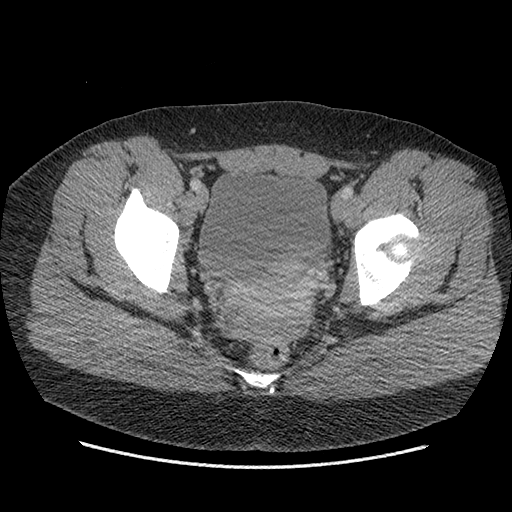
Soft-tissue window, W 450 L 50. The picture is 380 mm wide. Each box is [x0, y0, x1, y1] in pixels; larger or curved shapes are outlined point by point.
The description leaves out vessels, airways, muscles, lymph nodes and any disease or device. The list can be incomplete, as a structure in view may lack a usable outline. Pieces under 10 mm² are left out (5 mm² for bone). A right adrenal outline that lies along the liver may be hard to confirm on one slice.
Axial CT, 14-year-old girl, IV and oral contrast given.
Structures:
Urinary bladder at outline 231,173 318,182 326,192 329,232 326,250 304,263 252,279 211,273 200,259 198,239 214,184 220,177. Rectum: [248, 339, 289, 369]. The uterus and cervix are at outline 296,268 309,268 317,282 315,304 307,326 301,333 290,339 281,336 246,339 228,327 222,312 226,282 255,280. Left femoral head at [393, 244, 407, 256]. The other bones are at outline 133,189 139,191 149,208 167,216 178,229 178,241 169,283 162,292 148,287 138,279 114,243 116,221; outline 239,371 248,374 253,373 256,375 274,374 276,375 276,377 265,386 260,386 248,382; outline 396,214 412,222 417,228 418,235 416,237 401,236 382,243 378,248 390,260 398,263 409,262 410,270 393,292 376,303 364,305 360,301 357,278 354,251 356,235 371,220. Skin surface: outline 274,100 311,102 412,122 484,159 494,168 510,219 510,293 491,355 461,407 442,421 386,441 340,451 275,455 230,450 196,451 145,441 101,427 50,403 24,363 1,293 1,218 13,183 58,146 114,118 163,106.